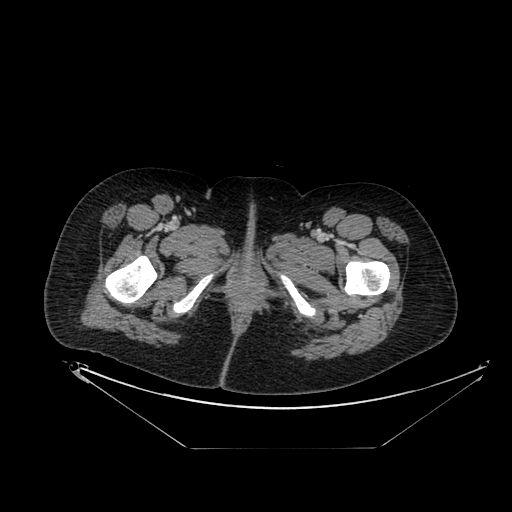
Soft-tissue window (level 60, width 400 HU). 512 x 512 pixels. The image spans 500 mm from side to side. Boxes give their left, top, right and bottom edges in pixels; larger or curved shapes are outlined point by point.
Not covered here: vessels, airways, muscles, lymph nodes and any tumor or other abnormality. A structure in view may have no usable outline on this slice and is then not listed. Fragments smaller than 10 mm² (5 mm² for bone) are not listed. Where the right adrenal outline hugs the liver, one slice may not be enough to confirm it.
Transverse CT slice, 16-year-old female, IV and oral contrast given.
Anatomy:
| Structure | Location |
|---|---|
| Right proximal femur | outline (142, 255) (146, 256) (154, 270) (156, 274) (155, 279) (136, 299) (129, 302) (118, 300) (110, 293) (106, 286) (106, 280) (108, 276) (128, 266) |
| Left proximal femur | outline (349, 262) (384, 263) (387, 266) (389, 272) (388, 282) (385, 290) (381, 293) (376, 294) (355, 294) (347, 291) (346, 265) |
| Other bones | outline (210, 274) (212, 275) (211, 278) (194, 300) (192, 306) (186, 311) (176, 312) (174, 310) (174, 304) (186, 297) (203, 278); outline (283, 275) (290, 280) (298, 293) (314, 309) (312, 315) (302, 313) (298, 309) (296, 302) (281, 277) |
| Skin surface | outline (146, 167) (188, 172) (209, 184) (231, 176) (267, 176) (283, 180) (301, 192) (348, 182) (371, 182) (395, 190) (425, 219) (449, 267) (457, 294) (457, 314) (451, 331) (436, 346) (370, 379) (336, 391) (301, 397) (250, 397) (222, 389) (185, 387) (105, 355) (62, 345) (50, 333) (44, 316) (44, 286) (62, 228) (79, 200) (99, 182) (116, 172) |